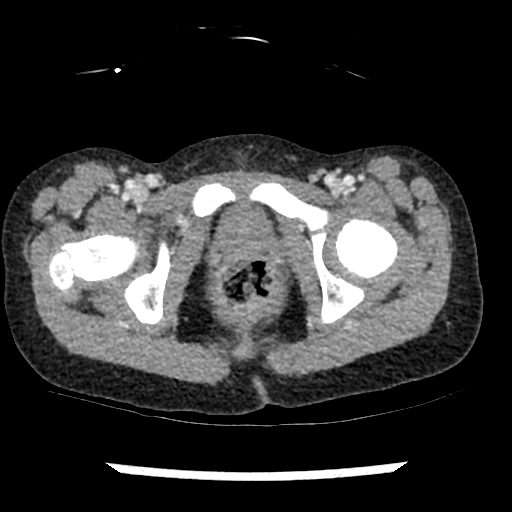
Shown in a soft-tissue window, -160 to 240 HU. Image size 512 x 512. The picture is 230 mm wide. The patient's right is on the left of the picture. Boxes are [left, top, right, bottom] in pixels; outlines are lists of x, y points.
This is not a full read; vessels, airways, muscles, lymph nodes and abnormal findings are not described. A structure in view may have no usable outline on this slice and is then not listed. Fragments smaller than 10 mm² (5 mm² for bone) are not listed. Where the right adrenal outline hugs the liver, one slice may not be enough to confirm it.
Pediatric CT, axial slice, 5-year-old girl, contrast-enhanced.
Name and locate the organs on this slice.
[{"structure": "urinary bladder", "location": ["[216, 203, 272, 246]"]},
{"structure": "rectum", "location": ["outline 250,247 264,248 273,253 278,263 280,281 277,294 270,306 258,315 246,318 235,316 221,306 215,289 215,271 227,252 235,248"]},
{"structure": "right proximal femur", "location": ["outline 100,234 125,235 133,238 137,242 139,252 132,266 123,273 96,281 86,281 77,277 72,287 62,291 58,289 49,274 53,255 66,242 79,242"]},
{"structure": "left proximal femur", "location": ["outline 353,218 365,219 379,224 392,235 397,245 396,256 391,265 372,277 362,277 353,273 340,262 336,253 335,244 338,234 344,224"]},
{"structure": "other bones", "location": ["outline 162,244 164,244 168,251 170,264 162,298 162,316 153,324 144,323 137,318 128,305 125,298 125,290 137,277 145,273 149,274 154,270", "[193, 183, 235, 216]", "outline 262,183 277,183 302,202 325,211 327,214 326,223 320,228 311,230 308,224 301,218 285,216 267,203 252,199 250,197 251,193", "outline 323,232 325,233 325,239 322,246 321,258 326,269 336,278 341,278 363,291 363,298 355,306 341,317 328,323 324,322 321,316 323,294 314,263 312,243 312,236"]},
{"structure": "skin surface", "location": ["outline 234,134 274,136 322,152 400,145 418,150 439,164 463,198 477,250 482,313 477,335 467,353 456,364 436,375 388,389 302,407 271,407 231,417 145,409 69,391 43,378 20,351 1,300 0,219 19,183 42,164 85,148 110,148 146,160 159,160 194,143"]}]